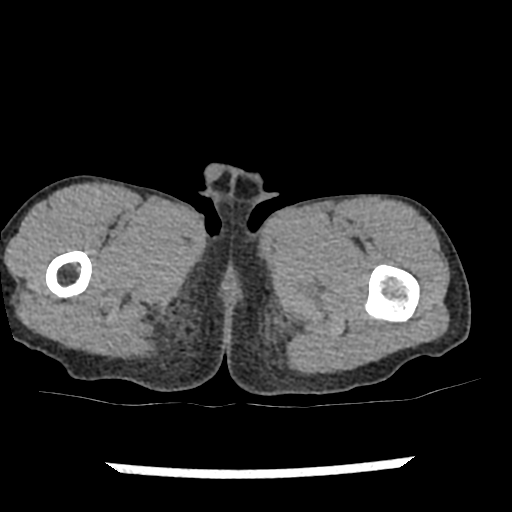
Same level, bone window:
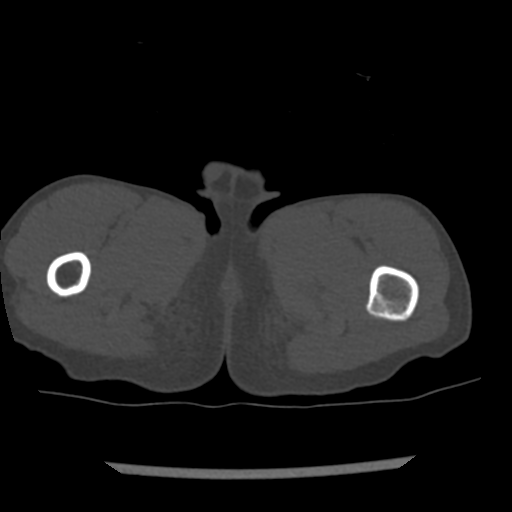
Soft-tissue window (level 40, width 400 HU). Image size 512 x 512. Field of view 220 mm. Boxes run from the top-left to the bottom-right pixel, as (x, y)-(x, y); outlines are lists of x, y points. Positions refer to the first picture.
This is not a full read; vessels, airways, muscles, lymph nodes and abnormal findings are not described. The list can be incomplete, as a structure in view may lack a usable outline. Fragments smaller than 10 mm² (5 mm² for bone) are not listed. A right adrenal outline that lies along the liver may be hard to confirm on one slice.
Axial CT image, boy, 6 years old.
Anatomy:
- Gonad (testis): (205, 164)-(225, 181)
- Bones: outline (69, 251) (83, 252) (90, 261) (92, 271) (88, 284) (83, 291) (75, 295) (60, 297) (47, 286) (45, 282) (45, 274) (48, 266) (54, 258); outline (379, 265) (389, 265) (403, 270) (410, 274) (417, 282) (419, 287) (418, 302) (413, 313) (404, 321) (376, 318) (370, 315) (365, 308) (369, 293) (369, 279) (374, 269)
- Skin surface: outline (210, 161) (223, 161) (224, 164) (246, 169) (263, 183) (267, 196) (249, 215) (247, 226) (251, 231) (257, 230) (278, 210) (324, 196) (391, 194) (426, 208) (449, 237) (465, 273) (471, 304) (465, 336) (448, 351) (411, 361) (372, 385) (331, 395) (285, 397) (256, 395) (223, 376) (175, 393) (154, 391) (112, 379) (81, 379) (17, 337) (1, 306) (4, 302) (0, 271) (1, 225) (29, 198) (66, 178) (109, 178) (158, 190) (186, 201) (202, 214) (205, 230) (214, 236) (222, 225) (213, 201) (203, 193) (201, 175)